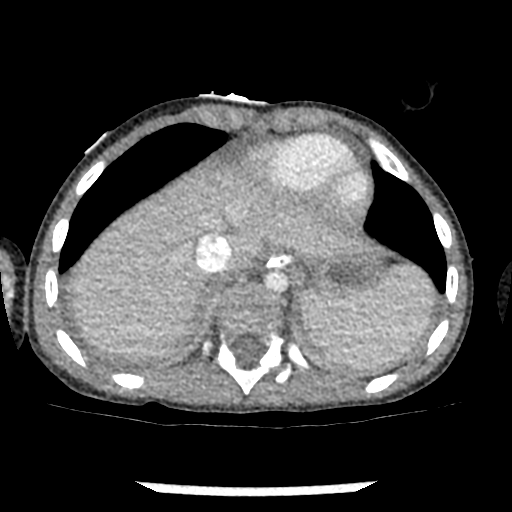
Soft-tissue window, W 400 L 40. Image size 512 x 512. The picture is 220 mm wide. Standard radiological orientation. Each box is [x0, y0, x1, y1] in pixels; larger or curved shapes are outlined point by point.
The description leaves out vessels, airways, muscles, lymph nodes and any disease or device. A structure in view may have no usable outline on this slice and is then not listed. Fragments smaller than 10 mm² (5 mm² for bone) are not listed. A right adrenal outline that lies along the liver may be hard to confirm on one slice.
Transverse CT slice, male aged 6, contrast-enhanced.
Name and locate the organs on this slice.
- Vertebral canal: outline 245,332 251,332 259,335 265,343 265,351 261,358 251,363 244,363 239,361 234,356 232,351 232,343 235,337
- Right lung: outline 175,124 198,124 219,130 225,135 225,140 118,213 79,256 61,270 60,255 70,221 84,195 125,152 147,136
- Left lung: outline 373,165 410,186 427,207 445,257 445,285 442,290 425,268 381,241 366,228 376,193
- Heart: outline 298,130 343,134 364,152 371,173 371,196 366,210 353,223 332,226 311,219 262,188 230,161 231,148 241,141
- Esophagus: outline 264,247 281,247 289,249 296,254 298,259 296,263 288,269 270,269 261,267 257,262 256,256 257,253
- Liver: outline 219,165 233,168 301,216 363,238 383,254 345,251 314,255 264,243 246,262 229,266 231,249 228,239 216,231 203,232 195,244 194,259 207,277 179,340 165,353 142,360 110,357 92,348 76,329 70,299 72,279 84,258 112,226 138,206 176,182
- Spleen: outline 397,264 417,266 428,277 432,288 431,314 418,340 395,359 370,367 348,365 326,354 304,321 303,293 309,288 332,293 363,290
- Stomach: outline 346,253 363,253 373,256 378,265 374,280 363,288 350,291 332,291 320,287 315,282 313,276 315,265 328,256
- Bone: [45, 270, 57, 306]; [52, 219, 67, 251]; [57, 330, 85, 366]; [76, 162, 103, 194]; [113, 374, 143, 388]; outline 272,335 282,340 279,348 279,363 276,366 270,367 254,383 249,391 245,393 233,376 222,367 218,361 220,348 223,344 226,346 234,357 235,366 238,369 251,371 257,369 260,366 260,360 270,347; [276, 367, 289, 382]; [289, 345, 307, 367]; [366, 374, 396, 392]; outline 372,140 383,145 399,160 407,173 406,180 394,175 383,167 371,144; [427, 320, 448, 354]; [434, 214, 451, 247]; [446, 266, 458, 302]
- Body surface (skin): outline 192,96 226,98 252,106 306,100 346,108 384,128 417,161 457,219 473,274 473,304 465,334 451,362 438,377 418,391 382,405 306,413 190,413 155,404 110,403 83,395 63,383 15,333 1,308 4,304 0,282 1,240 15,244 30,241 76,165 105,142 122,123 159,104